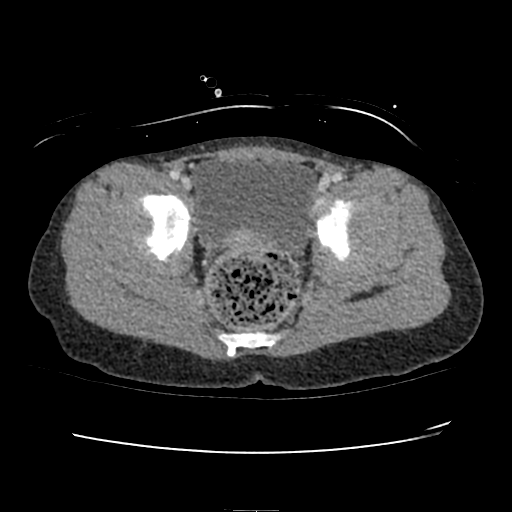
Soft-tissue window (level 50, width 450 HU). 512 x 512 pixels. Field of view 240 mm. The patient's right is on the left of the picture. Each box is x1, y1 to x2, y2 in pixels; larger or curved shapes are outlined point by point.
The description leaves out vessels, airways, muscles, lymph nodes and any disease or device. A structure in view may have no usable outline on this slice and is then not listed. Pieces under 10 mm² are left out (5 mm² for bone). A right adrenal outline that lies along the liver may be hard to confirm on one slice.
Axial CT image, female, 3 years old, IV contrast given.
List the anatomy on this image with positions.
[{"structure": "urinary bladder", "location": ["outline [210, 160, 275, 162, 310, 168, 316, 183, 311, 226, 304, 243, 285, 247, 252, 231, 239, 231, 216, 245, 203, 243, 196, 231, 197, 199, 192, 172, 198, 164]"]},
{"structure": "rectum", "location": ["outline [244, 245, 276, 248, 288, 255, 299, 271, 300, 287, 295, 303, 286, 316, 272, 327, 259, 330, 228, 327, 213, 314, 208, 304, 205, 281, 211, 264, 223, 252]"]},
{"structure": "uterus and cervix", "location": ["x1=226 y1=232 x2=266 y2=246"]},
{"structure": "skeleton", "location": ["x1=142 y1=195 x2=189 y2=259", "outline [255, 333, 262, 333, 269, 336, 275, 336, 276, 339, 271, 345, 259, 345, 253, 347, 239, 345, 235, 348, 235, 352, 232, 355, 229, 355, 227, 345, 220, 338, 220, 336, 223, 334, 231, 335]", "x1=317 y1=200 x2=350 y2=259"]},
{"structure": "outer skin contour", "location": ["outline [239, 136, 288, 138, 338, 154, 381, 162, 407, 172, 429, 187, 451, 216, 481, 281, 482, 312, 469, 341, 450, 357, 410, 373, 311, 391, 262, 385, 235, 389, 167, 387, 115, 377, 71, 357, 35, 307, 28, 285, 32, 257, 61, 199, 82, 178, 114, 160]"]}]